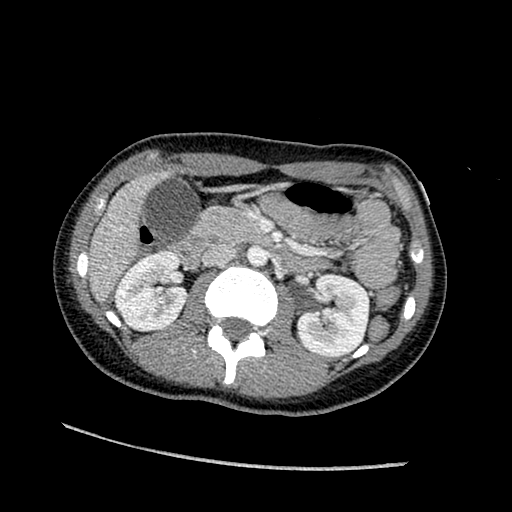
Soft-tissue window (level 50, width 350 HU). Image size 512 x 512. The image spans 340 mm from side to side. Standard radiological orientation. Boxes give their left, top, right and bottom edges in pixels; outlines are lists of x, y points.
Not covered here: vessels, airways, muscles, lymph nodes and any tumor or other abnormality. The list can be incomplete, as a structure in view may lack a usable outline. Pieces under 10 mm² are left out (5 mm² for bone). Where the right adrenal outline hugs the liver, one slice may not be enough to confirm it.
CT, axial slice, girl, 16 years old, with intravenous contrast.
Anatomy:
[{"structure": "spinal canal", "location": ["left=222, top=316, right=250, bottom=339"]},
{"structure": "liver", "location": ["outline (166, 171) (173, 175) (155, 182) (141, 201) (138, 216) (139, 246) (134, 258) (117, 279) (107, 298) (102, 303) (97, 303) (88, 282) (89, 249) (93, 233) (110, 200) (130, 181) (145, 174)", "outline (248, 183) (257, 185) (255, 187) (230, 192) (203, 192) (200, 189) (201, 186) (223, 187)"], "area": "21.7 cm²"},
{"structure": "gallbladder", "location": ["outline (171, 178) (183, 180) (193, 190) (197, 197) (199, 211) (195, 223) (186, 235) (176, 240) (163, 240) (154, 235) (146, 225) (142, 215) (142, 206) (147, 194) (156, 184)"], "area": "12.3 cm²"},
{"structure": "pancreas", "location": ["left=206, top=208, right=266, bottom=244"], "area": "7.9 cm²"},
{"structure": "duodenum", "location": ["outline (200, 221) (207, 236) (208, 242) (200, 254) (199, 264) (194, 268) (187, 269) (178, 256) (176, 247)"], "area": "4.0 cm²"},
{"structure": "small intestine", "location": ["outline (299, 182) (325, 184) (344, 194) (354, 204) (373, 198) (380, 198) (387, 204) (391, 223) (401, 231) (397, 277) (393, 281) (376, 288) (366, 286) (346, 268) (352, 243) (296, 240) (260, 209) (263, 192)", "left=279, top=246, right=328, bottom=272"], "area": "40.0 cm²"},
{"structure": "large intestine", "location": ["left=139, top=224, right=153, bottom=245", "left=367, top=314, right=389, bottom=342", "left=375, top=285, right=401, bottom=310"], "area": "5.3 cm²"},
{"structure": "right kidney", "location": ["outline (160, 251) (174, 252) (179, 264) (171, 275) (152, 286) (154, 288) (182, 287) (187, 295) (181, 310) (166, 327) (140, 331) (126, 323) (116, 306) (115, 291) (121, 278) (135, 263)"], "area": "17.9 cm²"},
{"structure": "left kidney", "location": ["outline (327, 274) (355, 281) (365, 290) (369, 299) (367, 323) (361, 342) (353, 350) (335, 356) (324, 356) (306, 349) (297, 329) (298, 320) (304, 312) (322, 312) (324, 308) (336, 306) (334, 300) (321, 303) (315, 292) (317, 279)"], "area": "18.9 cm²"},
{"structure": "bones", "location": ["left=77, top=254, right=87, bottom=275", "left=98, top=200, right=102, bottom=207", "left=106, top=312, right=120, bottom=326", "outline (230, 267) (242, 267) (258, 272) (273, 286) (277, 296) (276, 313) (265, 324) (256, 325) (236, 315) (218, 318) (210, 312) (205, 302) (206, 292) (210, 284)", "outline (216, 325) (218, 325) (222, 329) (222, 335) (229, 342) (233, 351) (237, 349) (240, 343) (247, 340) (249, 338) (249, 335) (253, 332) (256, 333) (263, 342) (264, 354) (258, 357) (246, 356) (239, 359) (236, 364) (233, 381) (228, 384) (224, 381) (226, 376) (225, 360) (221, 354) (208, 344) (209, 332)", "left=353, top=345, right=368, bottom=357", "left=404, top=298, right=415, bottom=318", "left=412, top=250, right=423, bottom=262"]},
{"structure": "skin surface", "location": ["outline (172, 132) (227, 132) (308, 144) (361, 144) (386, 150) (401, 159) (425, 191) (447, 270) (445, 299) (437, 327) (414, 364) (392, 384) (368, 399) (307, 417) (255, 415) (205, 401) (165, 399) (133, 389) (101, 371) (75, 341) (58, 304) (52, 275) (58, 232) (76, 197) (113, 156) (143, 138)"]}]